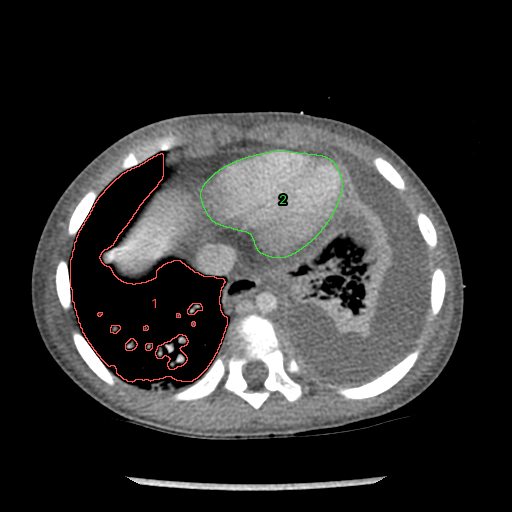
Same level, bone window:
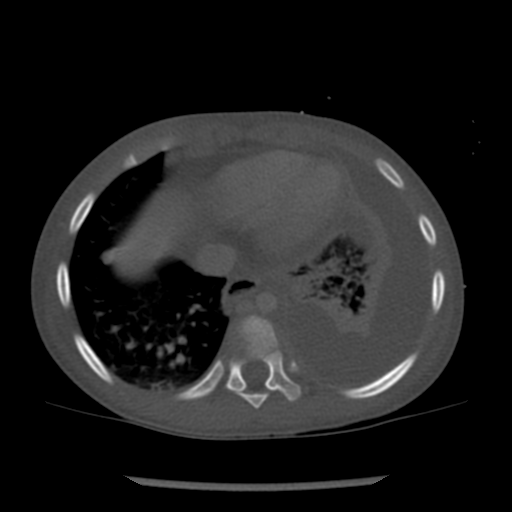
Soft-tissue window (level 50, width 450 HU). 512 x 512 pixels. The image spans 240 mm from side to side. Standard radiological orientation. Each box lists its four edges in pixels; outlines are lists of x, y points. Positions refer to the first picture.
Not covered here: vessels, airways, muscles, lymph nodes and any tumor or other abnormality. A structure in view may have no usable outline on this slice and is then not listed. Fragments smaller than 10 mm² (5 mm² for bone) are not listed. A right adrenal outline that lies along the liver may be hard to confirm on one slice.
Axial CT, 4-year-old boy, with intravenous contrast.
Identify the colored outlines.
1: right lung
2: heart
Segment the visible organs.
Right lung at outline (160, 153) (163, 154) (162, 179) (113, 245) (99, 257) (119, 279) (127, 283) (150, 280) (156, 276) (159, 267) (173, 260) (180, 260) (204, 276) (223, 278) (225, 282) (219, 303) (227, 317) (227, 325) (217, 352) (197, 378) (181, 381) (166, 376) (132, 382) (118, 375) (113, 365) (108, 366) (82, 332) (72, 301) (70, 259) (78, 232) (98, 197) (122, 173) with a hole (193, 303) (199, 303) (202, 309) (189, 314) (187, 310) with a hole (179, 334) (188, 341) (179, 348) (187, 359) (182, 365) (170, 369) (167, 365) (170, 358) (166, 355) (158, 358) (155, 352) (159, 345). Liver: outline (171, 190) (189, 192) (196, 199) (198, 217) (194, 229) (184, 240) (148, 266) (136, 271) (121, 269) (116, 262) (116, 254) (145, 217) (156, 197). Heart: outline (271, 151) (325, 156) (334, 162) (342, 180) (341, 195) (325, 226) (305, 246) (285, 257) (260, 253) (249, 233) (212, 221) (200, 198) (202, 186) (219, 169) (236, 160). Esophagus: outline (241, 275) (251, 275) (258, 278) (261, 283) (259, 289) (255, 293) (248, 296) (233, 299) (225, 299) (224, 290) (226, 285) (233, 278). The spinal canal is at outline (254, 360) (260, 360) (264, 362) (268, 367) (267, 377) (259, 383) (250, 383) (243, 376) (243, 369) (245, 365). The bones are at outline (61, 262) (63, 262) (67, 268) (69, 282) (69, 304) (67, 307) (62, 305) (56, 288) (56, 273) (58, 266); outline (90, 192) (92, 192) (95, 195) (93, 202) (77, 230) (74, 233) (70, 233) (69, 222) (72, 214) (82, 199); outline (75, 334) (78, 334) (84, 339) (102, 363) (112, 377) (113, 382) (111, 384) (102, 379) (87, 364) (76, 347) (74, 341); left=123, top=153, right=137, bottom=167; outline (219, 359) (221, 360) (223, 365) (223, 374) (215, 387) (207, 395) (189, 400) (176, 398) (178, 394) (200, 381); outline (232, 359) (245, 360) (245, 362) (241, 366) (241, 374) (246, 383) (246, 387) (244, 390) (246, 393) (268, 393) (267, 397) (259, 407) (255, 408) (241, 396) (229, 390) (225, 386) (230, 372) (229, 362); outline (252, 315) (267, 320) (272, 326) (277, 340) (276, 348) (282, 355) (283, 370) (286, 375) (300, 387) (301, 392) (299, 396) (292, 401) (279, 390) (272, 391) (264, 385) (269, 374) (268, 367) (264, 361) (250, 356) (248, 352) (247, 346) (249, 342) (244, 338) (240, 330) (244, 319); left=289, top=360, right=297, bottom=371; outline (415, 352) (417, 352) (417, 356) (411, 367) (399, 380) (381, 393) (371, 397) (360, 399) (348, 398) (341, 393) (342, 390) (359, 387) (373, 381) (389, 371) (410, 354); left=375, top=158, right=404, bottom=189; left=418, top=214, right=436, bottom=246; outline (437, 269) (439, 269) (444, 276) (445, 290) (442, 303) (438, 311) (434, 313) (431, 304) (431, 283) (434, 272). Skin surface: outline (258, 111) (303, 113) (355, 126) (387, 145) (420, 178) (449, 225) (461, 267) (463, 308) (453, 350) (436, 378) (407, 404) (385, 415) (340, 427) (287, 437) (204, 439) (132, 423) (100, 404) (76, 384) (53, 358) (40, 335) (32, 305) (31, 285) (34, 258) (44, 226) (76, 176) (127, 134) (178, 116).